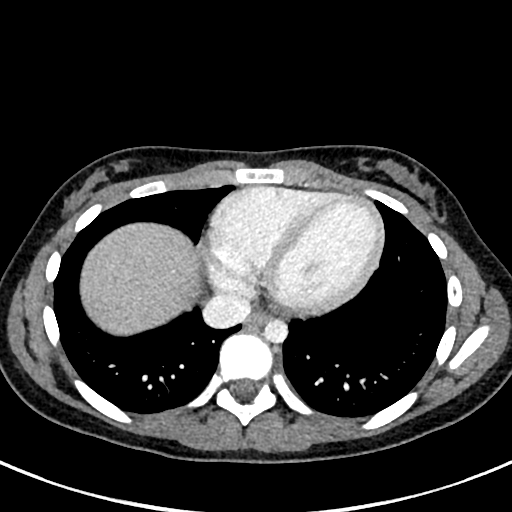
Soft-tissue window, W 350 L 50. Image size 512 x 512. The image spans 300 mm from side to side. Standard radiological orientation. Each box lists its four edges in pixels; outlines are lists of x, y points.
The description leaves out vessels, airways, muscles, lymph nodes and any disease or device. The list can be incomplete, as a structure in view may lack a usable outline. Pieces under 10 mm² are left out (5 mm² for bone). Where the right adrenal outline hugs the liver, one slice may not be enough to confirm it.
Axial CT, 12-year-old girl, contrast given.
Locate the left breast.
Outline (357, 156) (400, 157) (406, 159) (440, 194) (449, 212) (448, 220) (446, 222) (437, 221) (424, 202) (402, 185) (377, 175) (363, 174) (350, 169) (347, 162) (350, 158).
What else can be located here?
- Spinal canal: left=230, top=380, right=259, bottom=400
- Right lung: outline (222, 186) (231, 188) (208, 213) (195, 239) (166, 223) (131, 221) (106, 233) (83, 259) (78, 277) (79, 302) (86, 317) (105, 334) (117, 338) (131, 337) (164, 326) (195, 309) (210, 328) (232, 329) (219, 344) (217, 364) (211, 377) (190, 400) (153, 412) (124, 409) (98, 393) (80, 376) (62, 345) (54, 311) (54, 282) (62, 258) (80, 231) (101, 213) (122, 202) (165, 192)
- Left lung: outline (379, 202) (403, 216) (424, 236) (437, 256) (445, 279) (443, 331) (429, 365) (404, 395) (372, 413) (327, 413) (311, 406) (294, 387) (284, 369) (283, 346) (293, 321) (321, 318) (346, 304) (360, 293) (380, 266) (386, 230) (377, 207)
- Heart: outline (264, 184) (342, 191) (371, 200) (383, 225) (383, 242) (372, 272) (354, 295) (329, 311) (292, 317) (208, 284) (200, 260) (200, 239) (213, 209) (236, 189)
- Esophagus: left=244, top=311, right=270, bottom=332
- Right breast: outline (123, 155) (140, 156) (143, 158) (143, 163) (132, 173) (92, 193) (67, 219) (60, 219) (60, 205) (65, 194) (93, 168) (103, 162)
- Liver: outline (138, 222) (169, 226) (190, 240) (199, 261) (201, 288) (191, 309) (155, 327) (128, 336) (117, 336) (97, 326) (84, 310) (79, 295) (80, 272) (87, 254) (101, 239) (116, 228)
- Bones: left=43, top=306, right=59, bottom=344; left=46, top=252, right=60, bottom=281; outline (97, 204) (101, 207) (97, 215) (84, 227) (76, 231) (75, 225) (79, 217) (85, 211); outline (77, 380) (85, 384) (98, 395) (114, 405) (130, 420) (128, 422) (119, 421) (107, 416) (95, 408) (80, 393) (75, 384); outline (159, 181) (163, 182) (165, 187) (164, 191) (154, 192) (138, 197) (133, 197) (130, 195) (130, 193) (134, 189) (140, 186); outline (242, 334) (254, 336) (267, 346) (271, 355) (271, 364) (267, 372) (257, 379) (238, 377) (230, 378) (226, 381) (222, 380) (204, 403) (190, 405) (206, 390) (214, 375) (220, 378) (222, 377) (220, 361) (222, 347) (232, 336); outline (265, 385) (267, 385) (269, 388) (270, 392) (275, 398) (275, 401) (270, 407) (264, 409) (253, 416) (245, 425) (234, 413) (222, 407) (217, 402) (218, 393) (225, 389) (228, 391) (233, 399) (240, 405) (251, 405) (260, 392) (260, 390); left=236, top=169, right=283, bottom=183; outline (276, 375) (280, 375) (283, 378) (288, 389) (310, 411) (309, 413) (302, 413) (292, 408) (287, 403) (274, 382) (274, 376); outline (411, 393) (415, 393) (416, 397) (411, 405) (404, 412) (391, 421) (376, 428) (368, 429) (364, 427) (364, 425) (377, 413); outline (367, 190) (380, 192) (393, 198) (400, 202) (407, 211) (403, 213) (390, 207) (380, 200) (367, 194); left=428, top=233, right=446, bottom=258; outline (450, 327) (453, 327) (455, 329) (454, 341) (447, 357) (442, 363) (439, 363) (436, 356) (436, 352) (444, 333); left=448, top=276, right=462, bottom=306; outline (485, 326) (488, 329) (487, 335) (481, 343) (457, 367) (451, 368) (450, 362) (458, 353) (465, 341) (478, 328)
- Skin surface: outline (329, 144) (390, 148) (424, 165) (452, 192) (483, 241) (510, 269) (510, 381) (474, 412) (404, 445) (355, 457) (291, 464) (184, 461) (127, 449) (62, 427) (30, 408) (1, 378) (1, 271) (51, 196) (77, 171) (102, 156) (137, 146) (278, 150)